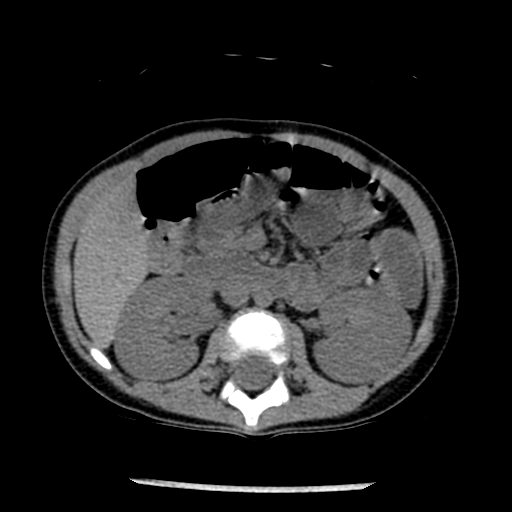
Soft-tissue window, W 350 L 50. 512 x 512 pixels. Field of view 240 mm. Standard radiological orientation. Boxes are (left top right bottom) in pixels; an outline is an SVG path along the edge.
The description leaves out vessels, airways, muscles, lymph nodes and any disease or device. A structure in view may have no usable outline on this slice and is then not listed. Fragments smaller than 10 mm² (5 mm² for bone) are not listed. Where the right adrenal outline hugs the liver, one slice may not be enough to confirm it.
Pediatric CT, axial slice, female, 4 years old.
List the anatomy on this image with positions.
| Label | Position |
|---|---|
| Liver | outline M127 172L132 177L133 204L145 240L146 269L126 294L107 345L100 347L87 333L76 304V249L95 203Z; 18.0 cm² |
| Right kidney | outline M163 274L201 282L209 288L211 296L207 301L179 307L172 316L173 326L199 346L200 354L195 365L175 378L149 381L122 368L115 356L114 337L122 308L131 292L145 280Z; 15.7 cm² |
| Large intestine | outline M229 137L257 138L262 146L236 186L200 200L185 219L166 222L177 228L181 248L179 268L174 272L151 271L148 268V241L142 224L148 216L142 214L137 206L136 172L183 148Z; (346 162 369 188); outline M377 266H382L389 274L397 297L392 296L378 287L368 284L364 280L368 272Z; 20.4 cm² |
| Small intestine | outline M274 140L303 142L336 154L343 161L350 183L356 190L374 179L384 186L390 203L378 227L406 229L416 236L421 246L425 277L417 308L412 309L400 301L394 278L381 262L373 264L357 284L324 296L313 311H302L282 300L274 291L286 284L284 267L289 263L313 264L316 260L296 237L292 221L274 208L263 215L267 242L258 249L248 251L234 247L214 252H182L180 224L194 214L200 203L236 189L262 150Z; 47.0 cm² |
| Duodenum | outline M233 250H242L262 264L280 270L284 275L283 284L278 287L267 286L254 290L237 279H231L218 287H212L183 272L184 260L190 255H206Z; 6.1 cm² |
| Left kidney | outline M353 287H370L387 294L407 312L412 323L410 343L399 361L382 375L362 383H345L329 377L318 367L313 355L314 345L325 326L319 313L320 304L329 296Z; 16.4 cm² |
| Bones | (91 349 110 368); outline M280 377L287 392V399L279 405H271L264 409L257 416V420L254 425H249L246 422V418L241 410L231 404L228 401V398L224 397L222 394L225 386L229 382L234 387L235 391L239 390L251 400H253L267 391Z; outline M251 312H262L278 322L281 328L283 340L273 347L271 351L283 356L284 359L279 363H276L272 359L268 351L257 349L255 347L242 349L231 336L229 329L232 323L239 317Z |
| Skin surface | outline M206 118L295 120L340 130L370 144L408 170L441 209L453 239L459 272L455 322L449 340L429 374L400 403L382 415L346 429L265 437L173 427L111 403L87 385L62 354L50 328L42 297L44 242L58 203L85 172L131 142L170 124Z |